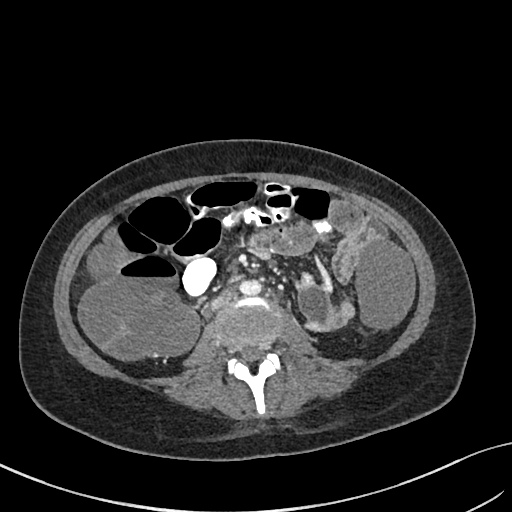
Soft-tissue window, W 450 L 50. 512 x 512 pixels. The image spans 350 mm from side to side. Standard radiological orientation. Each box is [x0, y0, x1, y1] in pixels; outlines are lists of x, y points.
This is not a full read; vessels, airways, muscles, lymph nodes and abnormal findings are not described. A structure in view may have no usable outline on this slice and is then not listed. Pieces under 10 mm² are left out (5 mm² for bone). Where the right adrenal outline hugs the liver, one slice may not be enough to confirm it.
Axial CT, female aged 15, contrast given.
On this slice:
[{"structure": "large intestine", "location": ["outline 160,194 180,198 192,217 183,236 173,245 161,246 159,251 176,267 179,296 198,314 200,331 193,347 182,355 122,360 100,350 78,322 78,305 94,281 88,273 86,260 116,220 140,201", "outline 377,238 389,240 409,254 415,277 411,307 396,327 386,331 374,329 362,322 355,286 360,253 369,241"]},
{"structure": "small intestine", "location": ["outline 216,180 281,182 325,190 373,216 388,229 390,235 373,237 362,246 346,285 334,277 330,257 320,242 304,254 273,254 264,260 248,251 247,243 255,230 239,220 222,229 212,254 216,263 215,276 195,297 183,284 185,265 169,250 193,224 194,218 184,196 198,186", "[225, 273, 246, 285]", "outline 314,252 318,254 330,276 333,287 331,302 336,306 348,298 355,309 355,318 340,329 317,331 304,326 305,318 297,303 297,288 294,276 299,278 302,272 309,272 313,275 317,284 320,282 321,278 314,259"]},
{"structure": "bones", "location": ["outline 272,353 275,354 278,358 279,368 277,368 275,372 269,375 264,381 263,395 265,409 264,412 261,414 258,412 256,407 256,402 251,388 244,380 237,378 233,373 229,371 228,362 232,359 236,360 246,366 249,373 252,376 255,376 259,371 260,364 267,358 266,357 268,354", "outline 249,297 261,298 267,304 268,307 266,308 263,305 242,305 237,307 235,306 238,301"]},
{"structure": "skin surface", "location": ["outline 242,138 300,144 358,162 402,186 435,216 461,258 475,309 473,341 455,394 443,406 419,419 361,439 306,453 259,456 239,461 191,461 125,451 52,419 28,393 18,355 18,326 24,288 34,258 52,225 82,192 124,164 183,144"]}]